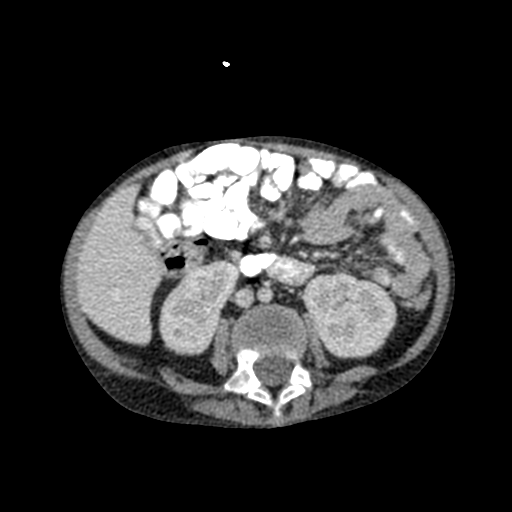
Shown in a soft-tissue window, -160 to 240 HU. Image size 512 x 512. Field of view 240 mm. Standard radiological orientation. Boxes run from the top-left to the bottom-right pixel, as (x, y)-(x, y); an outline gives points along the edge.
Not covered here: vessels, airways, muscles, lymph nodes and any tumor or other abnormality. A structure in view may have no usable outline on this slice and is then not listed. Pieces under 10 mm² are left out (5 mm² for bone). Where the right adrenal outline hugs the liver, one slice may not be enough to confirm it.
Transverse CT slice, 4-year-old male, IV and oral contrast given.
Structures:
- Liver: outline (135, 183) (140, 186) (133, 201) (131, 223) (161, 274) (150, 299) (150, 338) (145, 344) (120, 339) (100, 327) (82, 309) (76, 292) (78, 255) (88, 230) (106, 201)
- Small intestine: outline (221, 142) (286, 153) (294, 158) (296, 164) (305, 155) (345, 162) (381, 179) (416, 220) (419, 226) (416, 236) (432, 259) (419, 292) (402, 297) (389, 286) (361, 275) (374, 266) (405, 270) (378, 243) (378, 234) (385, 228) (381, 218) (361, 224) (350, 236) (334, 243) (313, 244) (302, 238) (300, 222) (307, 210) (318, 201) (328, 207) (346, 188) (333, 187) (324, 179) (317, 191) (303, 189) (296, 184) (297, 169) (290, 187) (273, 202) (260, 195) (257, 185) (251, 188) (247, 205) (267, 224) (244, 241) (219, 239) (201, 231) (192, 236) (170, 237) (150, 249) (133, 222) (138, 198) (150, 191) (162, 170); (239, 253)-(315, 286)
- Large intestine: (152, 234)-(212, 278); outline (426, 282) (430, 282) (433, 285) (433, 290) (429, 302) (422, 311) (419, 311) (414, 307) (403, 307) (398, 303) (398, 300) (412, 298) (420, 294) (424, 290)
- Right kidney: outline (220, 260) (230, 262) (238, 271) (239, 277) (226, 303) (219, 310) (219, 321) (213, 337) (207, 347) (196, 355) (177, 353) (164, 343) (160, 334) (162, 305) (172, 288) (186, 273)
- Left kidney: outline (339, 273) (377, 284) (395, 307) (393, 327) (384, 343) (368, 355) (344, 358) (328, 350) (304, 302) (304, 289) (313, 278) (321, 274) (334, 276)
- Bones: outline (242, 350) (251, 350) (258, 354) (252, 363) (252, 369) (260, 383) (258, 388) (268, 395) (271, 402) (270, 403) (265, 403) (251, 398) (248, 396) (247, 392) (238, 392) (231, 389) (227, 389) (225, 387) (233, 373) (238, 370) (238, 354); outline (297, 365) (307, 372) (310, 384) (309, 386) (304, 386) (303, 387) (304, 391) (302, 393) (297, 395) (295, 397) (290, 398) (283, 403) (281, 403) (276, 410) (278, 412) (277, 414) (276, 413) (276, 407) (280, 402) (280, 396) (282, 392) (292, 384) (290, 381) (292, 372)
- Skin surface: outline (264, 135) (303, 138) (351, 152) (388, 171) (424, 200) (447, 236) (454, 263) (454, 296) (443, 335) (429, 360) (407, 383) (375, 402) (337, 415) (282, 427) (244, 429) (174, 423) (136, 413) (117, 402) (97, 382) (68, 333) (60, 301) (60, 274) (72, 233) (93, 200) (142, 159) (179, 144)